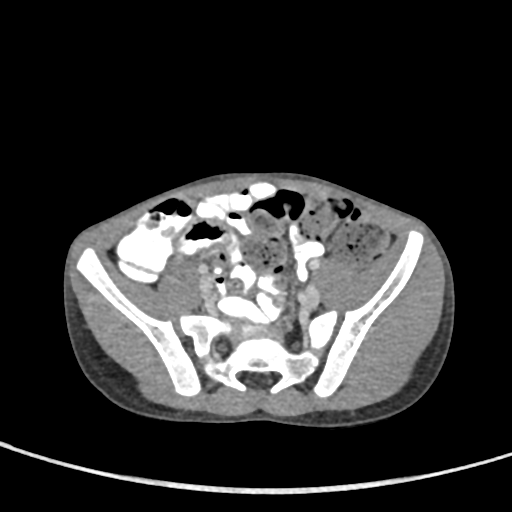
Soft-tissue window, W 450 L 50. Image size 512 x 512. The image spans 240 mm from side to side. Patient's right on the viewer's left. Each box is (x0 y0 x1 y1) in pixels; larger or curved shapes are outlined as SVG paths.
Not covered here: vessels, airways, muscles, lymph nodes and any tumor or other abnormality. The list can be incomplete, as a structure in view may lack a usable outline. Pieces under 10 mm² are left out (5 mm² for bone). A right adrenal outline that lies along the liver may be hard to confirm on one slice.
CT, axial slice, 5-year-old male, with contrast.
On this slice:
[{"structure": "small intestine", "location": ["outline M261 180L271 182L276 189L253 200L244 211L243 218L251 233L239 239V247L245 264L255 274L272 277V283L278 290L287 291L285 305L273 322L258 324L223 313L218 306L219 292L212 277V268L194 255L171 254L153 282L131 279L118 267L116 248L120 239L135 227L138 217L150 206L171 196L182 195L197 200L207 194L238 190Z", "outline M292 223L296 225L300 235L305 240L319 242L323 244L324 247L322 255L312 257L307 261L305 266L308 273V278L304 282L298 278L296 273V260L290 242L288 230V227Z"]},
{"structure": "large intestine", "location": ["outline M280 188L351 198L389 231L388 249L362 269L337 257H324V244L304 238L294 221L283 234L287 245V284L280 289L275 285L273 276L258 274L250 268L241 249L242 238L254 233L244 213L253 202Z"]},
{"structure": "skeleton", "location": ["outline M87 249L95 253L109 278L132 304L146 315L171 324L195 370L199 382V389L195 394L183 395L176 390L164 362L149 338L79 270L78 261Z", "outline M184 316H210L222 322H225L229 325L230 329L226 332H220L215 335L209 343V349L207 353L201 356L196 352L194 348L193 339L186 334L181 327L180 320Z", "outline M260 338H268L277 342L293 355L309 352L316 358L317 363L303 379L276 392L272 389L281 379V374L274 370L243 369L238 371L235 377L243 385L242 390L225 384L207 372L208 363L224 362L241 343Z", "(309 311 336 347)", "outline M413 231L418 232L423 240L409 278L368 328L337 387L326 396L318 395L315 387L346 314L363 306L380 289L398 262L408 236Z"]},
{"structure": "outer skin contour", "location": ["outline M253 172L297 174L328 181L417 218L438 240L453 280L451 338L435 379L425 393L402 412L375 423L342 429H316L267 421L170 423L125 411L104 396L83 372L70 342L64 310V268L68 251L77 236L130 206L169 194L192 181L218 174Z"]}]